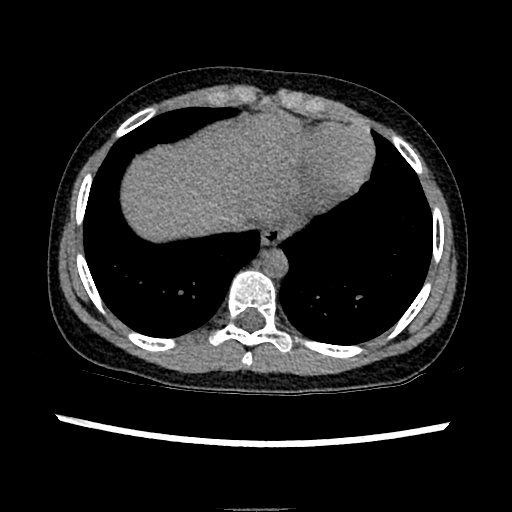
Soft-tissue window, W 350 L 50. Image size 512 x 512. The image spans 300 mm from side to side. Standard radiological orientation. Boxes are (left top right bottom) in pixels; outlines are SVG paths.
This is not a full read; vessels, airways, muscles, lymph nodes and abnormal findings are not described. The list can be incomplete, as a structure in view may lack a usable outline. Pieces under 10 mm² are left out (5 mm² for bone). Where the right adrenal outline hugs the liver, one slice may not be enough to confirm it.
Axial CT, 9-year-old female.
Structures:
Right lung: outline M183 108H227L233 109L234 113L197 125L172 141L154 143L133 153L117 184V205L125 225L140 240L157 246L218 234L254 231L259 237V247L233 274L219 306L206 321L174 337H155L127 325L104 302L86 260L84 215L92 183L110 149L123 136L149 120Z
Liver: outline M263 113L277 114L293 122L276 141L275 159L288 197L307 217L303 223L270 221L251 228L168 241L146 239L133 229L121 208L120 189L124 175L135 159L160 146L188 138L215 122Z
Spinal canal: (240 309 262 330)
Esophagus: (261 227 281 245)
Heart: outline M315 119L339 120L366 130L373 142V158L368 175L359 187L323 211L307 212L294 203L286 189L278 163L277 145L292 126Z
Left lung: outline M374 133L401 155L419 181L431 213V256L417 294L392 325L358 343H327L309 337L293 325L280 302V289L290 270V260L283 244L296 234L311 232L319 220L336 217L371 180L376 163Z
Skeleton: outline M87 175H89L91 182L83 216L80 222L78 223L76 220L77 198L82 182Z; outline M79 255L85 261L97 291L103 311H101L95 305L82 283L77 269V257Z; outline M148 108H153L155 110V113L126 133L122 135L117 134L118 129L124 122L132 116Z; (129 333 173 351); outline M245 272L260 273L271 282L275 307L273 323L278 332H283L289 337L291 341L288 350L282 351L271 342L246 344L232 337L217 344L211 342V339L220 330L230 324L251 334L264 328L267 323L265 316L253 305L247 306L234 316L230 312L229 300L233 283L240 274Z; (242 353 251 364); (306 342 360 357); outline M427 284H429L430 290L426 300L419 311L402 330L392 337H390L389 336L395 329L403 315L421 290Z; outline M394 138H398L406 143L414 152L420 162L421 171L418 172L415 170L407 161L396 146Z; (433 208 444 261)
Outer skin contour: outline M211 66L306 72L359 84L403 108L423 127L442 153L463 205L467 277L461 310L449 340L438 356L413 379L389 387L304 395L190 391L99 367L83 358L63 337L50 306L47 262L54 201L71 155L88 130L134 90L168 74Z